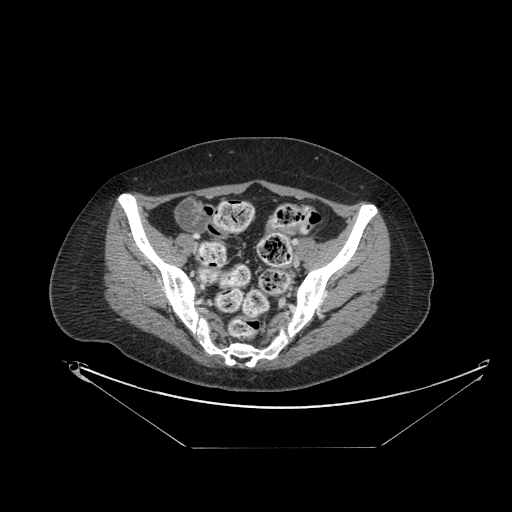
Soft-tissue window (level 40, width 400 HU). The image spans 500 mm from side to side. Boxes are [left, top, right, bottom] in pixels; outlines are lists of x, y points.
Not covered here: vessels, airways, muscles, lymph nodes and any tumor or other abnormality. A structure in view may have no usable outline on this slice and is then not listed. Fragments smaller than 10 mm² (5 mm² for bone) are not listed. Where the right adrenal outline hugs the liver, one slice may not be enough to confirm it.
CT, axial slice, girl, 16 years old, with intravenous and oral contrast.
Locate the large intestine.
Outline 226,199 244,199 254,208 254,216 248,226 223,240 226,261 221,269 227,271 241,263 249,270 249,281 241,290 244,294 258,287 260,274 269,267 258,256 256,245 275,208 284,203 308,204 322,214 322,220 311,230 289,239 292,282 285,293 294,293 295,304 291,312 285,313 277,305 283,293 267,295 269,308 258,317 252,317 239,308 233,312 221,311 214,304 219,285 216,282 206,285 197,278 197,250 202,241 210,239 208,219 202,206 217,206.
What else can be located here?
- Small intestine: [173, 196, 206, 233]
- Rectum: [227, 314, 260, 340]
- Bones: outline 122,194 128,194 135,199 145,236 157,256 164,262 179,268 191,282 194,288 193,306 198,315 197,320 201,318 205,321 207,334 212,344 225,354 228,351 225,348 234,343 246,344 257,350 263,350 283,331 287,342 274,357 260,358 250,367 246,363 252,359 251,355 240,357 231,353 229,357 235,363 228,365 221,354 211,354 206,351 198,337 175,312 166,295 160,270 137,246 128,217 118,199; outline 363,205 374,206 376,212 365,225 356,250 349,260 328,278 324,288 324,295 313,314 299,330 290,336 288,326 293,320 297,306 297,291 299,287 311,271 327,265 340,252 349,237 360,208
- Skin surface: outline 250,136 296,138 323,146 369,170 400,194 421,232 433,267 429,311 421,326 401,344 355,371 309,387 274,393 229,391 196,385 139,363 108,343 81,341 67,335 56,323 50,308 50,275 70,227 98,189 121,172 188,146